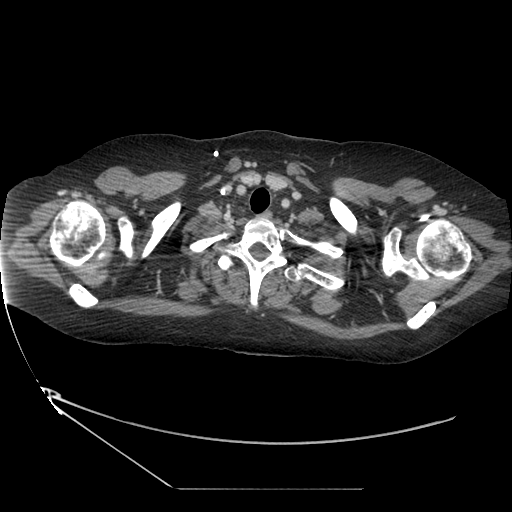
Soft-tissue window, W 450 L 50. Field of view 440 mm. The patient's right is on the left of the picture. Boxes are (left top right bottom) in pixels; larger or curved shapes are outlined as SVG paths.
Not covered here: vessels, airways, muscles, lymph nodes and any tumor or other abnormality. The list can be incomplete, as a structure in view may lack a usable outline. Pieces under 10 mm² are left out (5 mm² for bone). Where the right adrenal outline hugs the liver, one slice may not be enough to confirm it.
Axial CT image, boy aged 16, IV and oral contrast given.
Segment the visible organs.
Vertebral canal at (249 243 269 260). Esophagus: (259 213 270 216). Bone: outline M72 201H84L93 206L106 225V235L103 243L87 260L77 266L67 265L54 254L49 245L52 232L50 228L56 216L63 207Z; (69 283 97 307); (118 216 134 258); outline M176 202L179 203L180 208L177 217L152 250L146 256H142L144 248L150 239L153 231L152 220L161 211Z; outline M222 233H226L227 236L212 243L202 251L195 252L190 249V246L194 242L203 238L212 237Z; outline M262 217H266L272 222L278 231L281 228L287 229L312 243L329 242L340 248L342 253L340 257L332 258L310 245L299 244L294 240L280 239L279 243L282 247L280 255L286 262L275 267L263 277L257 304L254 306L250 301L249 273L243 260L229 254L228 257L232 263L227 269H222L217 262L222 255L228 254L224 250L228 249L230 244H236L241 240L244 227L248 221Z with a hole M257 241L262 242L271 252L261 262L256 260L249 252V248Z; outline M304 263L318 270L334 274L336 277L340 278L343 281V283L340 287L335 290H328L323 286L303 276L297 281L286 277L284 272L287 268L293 267L297 269L299 264Z; outline M332 198H337L354 215L357 222L356 229L354 232H350L344 228L333 215L330 209V200Z; outline M440 219L455 226L470 247L472 257L466 270L457 277L458 279L445 280L429 271L427 272L428 278L424 281L415 280L401 270L386 275L382 268V258L384 238L389 232L396 227L395 229L401 235L398 243L399 252L405 259L412 257L416 259L415 248L418 235L428 224Z; outline M429 301L435 303V311L419 327L411 328L407 324V321L409 318L413 317Z. Body surface (skin) at outline M252 130H270L336 142H386L405 146L428 154L483 185L503 201L509 216L511 272L505 305L426 355L403 363L382 364L329 357L250 355L167 343L105 345L67 335L4 302L0 283L1 219L8 194L16 184L122 136L173 134L205 139Z.